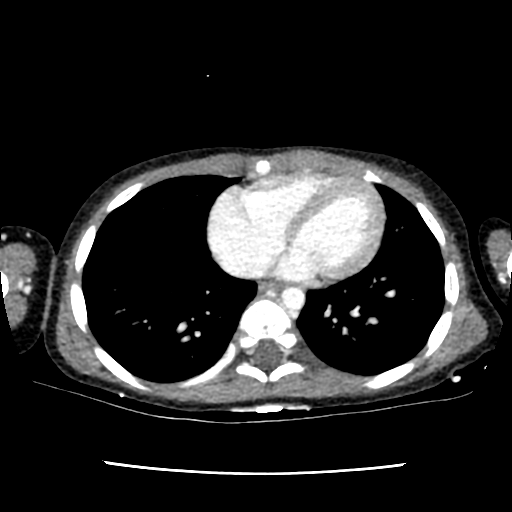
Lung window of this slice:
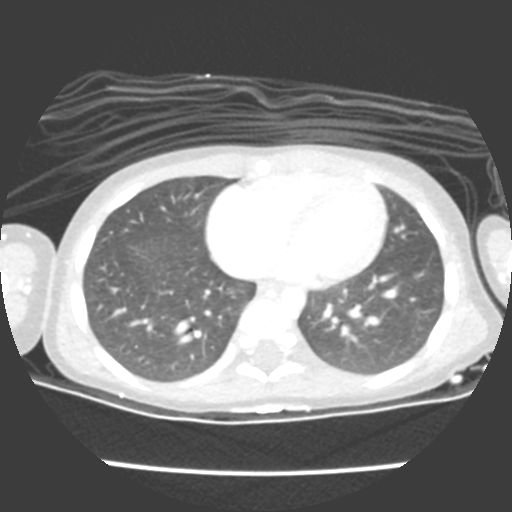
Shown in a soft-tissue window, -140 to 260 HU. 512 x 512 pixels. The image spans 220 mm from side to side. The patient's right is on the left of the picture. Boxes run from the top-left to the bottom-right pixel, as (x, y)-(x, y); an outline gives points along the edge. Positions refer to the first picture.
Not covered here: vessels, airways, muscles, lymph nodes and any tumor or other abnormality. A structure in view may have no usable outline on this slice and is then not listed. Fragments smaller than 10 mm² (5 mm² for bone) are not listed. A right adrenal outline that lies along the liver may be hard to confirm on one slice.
Transverse CT slice, male, younger than 2 years, contrast-enhanced.
Structures:
[{"structure": "right lung", "location": ["outline (194, 175) (237, 179) (213, 202) (207, 216) (205, 240) (211, 258) (223, 271) (235, 278) (252, 281) (257, 288) (241, 313) (224, 352) (211, 366) (179, 381) (156, 382) (130, 372) (97, 341) (88, 323) (82, 274) (96, 233) (113, 210) (158, 182)"]},
{"structure": "heart", "location": ["outline (290, 171) (348, 174) (363, 179) (375, 189) (385, 216) (379, 244) (366, 265) (320, 285) (302, 285) (280, 277) (238, 277) (220, 266) (207, 240) (209, 215) (216, 200) (232, 186)"]},
{"structure": "spinal canal", "location": ["(253, 339)-(283, 371)"]},
{"structure": "esophagus", "location": ["(258, 278)-(288, 297)"]},
{"structure": "left lung", "location": ["outline (380, 185) (406, 199) (437, 241) (444, 268) (444, 303) (426, 342) (414, 356) (380, 373) (363, 375) (333, 367) (315, 355) (300, 333) (297, 319) (308, 291) (326, 288) (356, 274) (376, 254) (386, 222) (384, 203) (377, 188)"]},
{"structure": "skeleton", "location": ["(1, 273)-(8, 295)", "(70, 284)-(86, 331)", "(75, 226)-(95, 271)", "outline (96, 348) (101, 349) (110, 356) (145, 389) (131, 385) (120, 379) (109, 370) (97, 357) (95, 353)", "(107, 183)-(141, 211)", "outline (231, 344) (235, 348) (233, 357) (213, 377) (203, 382) (187, 386) (183, 385) (184, 383) (200, 376) (218, 363) (228, 352) (228, 349)", "(236, 363)-(267, 382)", "(240, 299)-(295, 348)", "(256, 160)-(269, 174)", "(269, 362)-(303, 381)", "(364, 170)-(380, 181)", "(365, 363)-(413, 388)", "outline (418, 202) (426, 207) (439, 224) (444, 236) (443, 245) (439, 242) (422, 217) (416, 205)", "outline (446, 312) (451, 312) (452, 314) (448, 331) (439, 346) (431, 354) (427, 356) (426, 352) (428, 350) (428, 341) (430, 334) (440, 318)", "(445, 263)-(459, 304)", "(506, 253)-(510, 275)"]},
{"structure": "outer skin contour", "location": ["outline (216, 146) (335, 146) (385, 154) (424, 172) (471, 224) (495, 220) (509, 224) (510, 295) (501, 304) (499, 327) (491, 346) (444, 383) (389, 401) (315, 410) (297, 403) (277, 401) (240, 407) (229, 413) (188, 413) (140, 403) (79, 383) (43, 351) (24, 344) (16, 337) (1, 308) (4, 304) (0, 290) (1, 229) (16, 226) (49, 237) (58, 236) (94, 191) (115, 174) (166, 154)"]}]